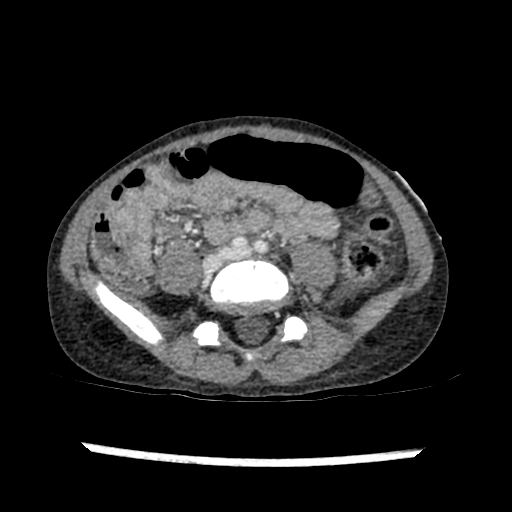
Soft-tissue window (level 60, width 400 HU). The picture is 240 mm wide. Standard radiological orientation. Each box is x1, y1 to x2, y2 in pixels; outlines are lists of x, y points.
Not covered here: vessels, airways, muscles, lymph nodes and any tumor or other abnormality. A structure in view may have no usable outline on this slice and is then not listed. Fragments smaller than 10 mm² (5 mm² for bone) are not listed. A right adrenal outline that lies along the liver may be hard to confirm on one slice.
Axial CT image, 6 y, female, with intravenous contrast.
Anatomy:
Small intestine: outline [190, 145, 202, 146, 210, 167, 228, 178, 283, 186, 309, 202, 325, 204, 337, 216, 338, 233, 330, 239, 310, 236, 302, 242, 287, 243, 272, 229, 265, 228, 213, 245, 207, 240, 200, 223, 200, 219, 211, 217, 192, 202, 181, 203, 159, 214, 161, 219, 183, 228, 183, 231, 176, 236, 161, 234, 152, 238, 151, 258, 155, 271, 151, 276, 145, 276, 128, 252, 116, 217, 106, 205, 107, 196, 115, 184, 139, 163, 173, 148]
Large intestine: outline [101, 209, 107, 209, 113, 215, 127, 253, 153, 289, 150, 293, 137, 296, 122, 291, 108, 283, 96, 267, 90, 252, 90, 231, 94, 218]; outline [236, 132, 339, 148, 364, 166, 383, 201, 375, 207, 366, 208, 358, 202, 337, 209, 323, 202, 309, 201, 284, 185, 243, 181, 224, 175, 211, 166, 206, 147, 210, 142]; outline [378, 212, 388, 214, 394, 221, 392, 235, 383, 246, 385, 263, 377, 276, 371, 281, 363, 284, 352, 283, 344, 277, 341, 267, 341, 251, 344, 241, 350, 232, 363, 227, 365, 217]
Skeleton: outline [99, 284, 105, 286, 114, 295, 146, 317, 159, 333, 159, 339, 153, 343, 143, 339, 111, 312, 102, 303, 98, 296, 96, 288]; x1=194 y1=322 x2=217 y2=345; outline [245, 260, 266, 262, 278, 269, 287, 281, 286, 293, 279, 299, 241, 302, 216, 301, 212, 297, 211, 287, 217, 275, 230, 264]; x1=283 y1=317 x2=306 y2=340
Outer skin contour: outline [241, 116, 292, 118, 329, 131, 387, 166, 428, 212, 445, 252, 447, 297, 433, 338, 422, 353, 399, 372, 368, 385, 303, 395, 203, 395, 101, 379, 76, 365, 61, 347, 49, 313, 47, 266, 54, 235, 72, 204, 99, 177, 156, 138, 195, 122]